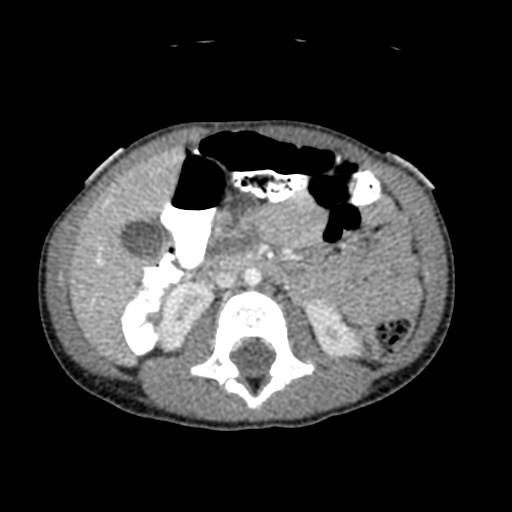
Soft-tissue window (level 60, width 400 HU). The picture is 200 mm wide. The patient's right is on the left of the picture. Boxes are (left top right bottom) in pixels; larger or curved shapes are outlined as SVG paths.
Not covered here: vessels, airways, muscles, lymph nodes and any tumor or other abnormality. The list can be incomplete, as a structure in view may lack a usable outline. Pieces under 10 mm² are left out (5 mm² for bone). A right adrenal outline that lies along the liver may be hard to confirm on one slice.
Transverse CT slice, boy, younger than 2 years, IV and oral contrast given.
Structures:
- Liver: outline M177 147L183 148L181 157L157 217L153 220H128L116 234L121 249L141 264L140 283L117 318L121 336L136 364L119 365L90 345L74 313L69 291L74 249L90 208L111 182L132 166Z
- Gallbladder: (119 221 163 261)
- Large intestine: outline M240 128L337 150L343 158L356 160L363 171L368 170L378 178L381 195L377 201L365 205L341 201L327 211L312 199L305 186L277 202L259 198L249 190L242 192L228 182L211 218L202 260L190 268L177 258L169 261L183 275L169 287L158 311L148 315L157 340L152 349L137 355L124 335L122 318L141 287L144 266L158 260L164 251L165 236L157 221L174 186L184 148L212 132L224 129L234 132Z; (368 315 414 355)
- Right kidney: outline M192 282H198L206 287L212 294L213 299L200 316L191 323L184 336L183 344L176 349L165 351L160 344L158 336V326L163 320L164 303L176 287Z
- Duodenum: outline M232 251L247 252L279 266L292 262L306 264L316 270L317 276L314 284L309 289L302 291L285 289L260 269L252 265L220 269L209 285L198 280L197 275L206 264L217 256Z
- Small intestine: outline M228 186L239 195L251 194L258 201L267 200L276 205L305 189L308 198L327 214L341 203L358 208L375 206L382 195L387 194L403 213L410 231V247L419 257L422 300L417 318L404 312L376 317L365 325H354L328 297L314 295L305 305H299L290 294L313 290L319 282L320 270L288 246H282L276 252L272 245L255 242L250 247L208 251L214 219L218 209L225 204Z
- Left kidney: outline M314 298L321 299L332 305L338 311L339 317L360 334L364 345V349L361 353L347 356H331L320 345L306 309L308 302Z
- Bones: outline M248 291L263 294L277 304L285 321L292 355L302 363L313 366L311 373L292 379L256 407H250L237 393L229 392L224 382L221 384L212 377L191 372L192 367L204 363L214 352L223 305L231 297Z with a hole M245 336H260L276 351L270 369L272 378L257 397H252L234 379L238 371L228 357L234 345Z
- Skin surface: outline M274 121L302 122L344 134L404 158L427 178L447 228L455 271L451 319L434 357L416 377L387 397L298 427L248 430L189 427L129 413L83 389L54 356L39 312L37 281L40 255L58 215L101 162L146 134L182 123L235 130Z